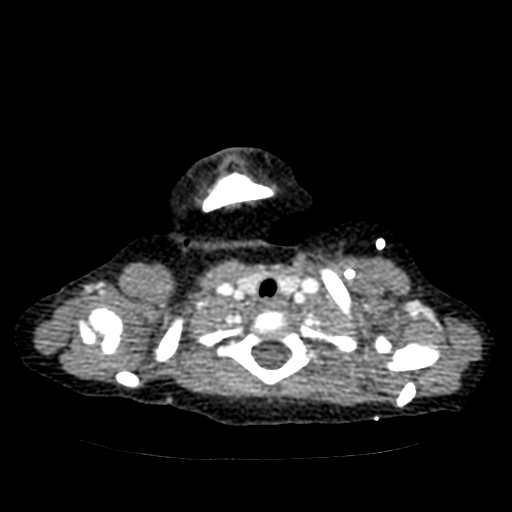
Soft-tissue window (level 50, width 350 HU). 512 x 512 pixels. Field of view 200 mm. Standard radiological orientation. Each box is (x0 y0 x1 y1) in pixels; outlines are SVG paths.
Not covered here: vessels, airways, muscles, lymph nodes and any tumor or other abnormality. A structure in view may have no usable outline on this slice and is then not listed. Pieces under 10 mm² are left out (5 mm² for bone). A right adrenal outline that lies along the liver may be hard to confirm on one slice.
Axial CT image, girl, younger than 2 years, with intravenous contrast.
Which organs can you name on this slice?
Spinal canal and esophagus.
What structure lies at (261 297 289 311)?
Esophagus.
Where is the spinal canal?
At (257 341 287 368).
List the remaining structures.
Bones: (80 322 95 343); (90 308 121 353); (116 371 138 386); (156 320 181 361); (200 329 240 345); outline M293 333L297 335L305 347V355L308 358V361L298 370L273 383H266L232 357L228 355H220L218 353L219 348H224L232 343L235 344L240 342L248 335L252 334L259 340L250 349V354L254 361L264 369L276 370L282 367L292 357V351L283 339Z; (255 312 282 331); (301 327 355 351); (326 274 347 305); (376 336 391 352); (388 344 438 370); (397 382 415 405)
Skin surface: outline M239 145L264 148L286 160L314 198L310 210L287 219L279 226L278 232L282 236L294 237L321 224L352 218L378 222L397 235L432 283L466 303L483 318L493 335L494 348L480 379L460 409L348 424L230 426L169 406L80 395L34 373L24 364L13 334L19 314L37 299L102 264L131 240L163 223L167 217L166 194L182 172L202 156Z